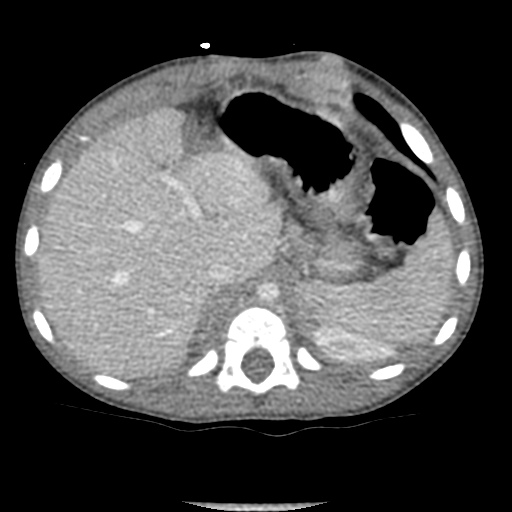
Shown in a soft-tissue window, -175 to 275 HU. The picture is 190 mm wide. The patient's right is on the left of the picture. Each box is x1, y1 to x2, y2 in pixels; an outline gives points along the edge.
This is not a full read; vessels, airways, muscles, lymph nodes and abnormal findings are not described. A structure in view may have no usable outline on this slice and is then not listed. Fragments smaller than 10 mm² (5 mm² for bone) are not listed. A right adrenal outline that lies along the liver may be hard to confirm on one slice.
Pediatric CT, axial slice, boy, younger than 2 years, with intravenous and oral contrast.
Structures:
Vertebral canal: x1=241 y1=348 x2=273 y2=379
Left lung: outline [357, 94, 363, 94, 373, 99, 391, 116, 398, 125, 404, 141, 415, 157, 414, 160, 397, 149, 382, 131, 360, 112, 354, 101, 354, 97]; area 1.7 cm²
Liver: outline [166, 106, 180, 108, 186, 113, 179, 132, 180, 150, 184, 156, 203, 150, 227, 152, 248, 163, 261, 176, 281, 208, 282, 230, 275, 256, 265, 268, 243, 279, 216, 286, 207, 295, 190, 334, 186, 360, 179, 369, 156, 380, 128, 379, 85, 363, 58, 337, 48, 319, 40, 292, 39, 248, 52, 201, 79, 154, 121, 122]; area 61.2 cm²
Spleen: outline [439, 210, 451, 237, 453, 274, 443, 312, 431, 335, 423, 342, 413, 345, 391, 342, 353, 327, 311, 316, 299, 307, 296, 291, 303, 280, 349, 286, 374, 280, 402, 266, 427, 234]; area 13.6 cm²
Stomach: outline [253, 87, 267, 88, 328, 114, 359, 141, 363, 162, 353, 200, 351, 228, 363, 244, 365, 261, 361, 271, 351, 279, 335, 281, 323, 274, 318, 264, 318, 238, 313, 216, 294, 199, 274, 169, 238, 150, 216, 128, 214, 113, 219, 102, 236, 90]; area 19.9 cm²
Large bowel: outline [374, 154, 392, 156, 405, 162, 430, 184, 437, 195, 425, 232, 409, 249, 390, 260, 382, 259, 371, 250, 358, 220, 366, 166]; area 8.4 cm²
Left kidney: x1=313 y1=322 x2=395 y2=364; area 3.2 cm²
Bone: x1=24 y1=227 x2=38 y2=254; x1=33 y1=311 x2=52 y2=340; x1=40 y1=161 x2=61 y2=191; x1=95 y1=375 x2=126 y2=389; x1=190 y1=350 x2=217 y2=375; outline [254, 307, 268, 310, 282, 321, 285, 329, 283, 337, 289, 346, 288, 355, 299, 380, 293, 389, 280, 383, 260, 392, 239, 385, 233, 385, 223, 391, 217, 383, 225, 362, 225, 344, 229, 339, 227, 334, 230, 325, 244, 310] with a hole [259, 345, 270, 352, 275, 365, 271, 373, 255, 385, 244, 375, 240, 363, 246, 351]; x1=297 y1=348 x2=319 y2=369; x1=371 y1=364 x2=403 y2=379; x1=401 y1=124 x2=432 y2=162; x1=435 y1=318 x2=456 y2=344; x1=446 y1=188 x2=464 y2=222; x1=456 y1=251 x2=470 y2=283
Body surface (skin): outline [300, 51, 336, 54, 376, 74, 422, 114, 450, 156, 471, 200, 483, 252, 481, 294, 465, 337, 437, 370, 405, 395, 380, 409, 351, 417, 193, 424, 118, 409, 90, 397, 65, 379, 42, 355, 26, 328, 18, 301, 15, 277, 18, 217, 30, 178, 41, 156, 64, 125, 88, 101, 144, 68, 193, 55, 261, 57]